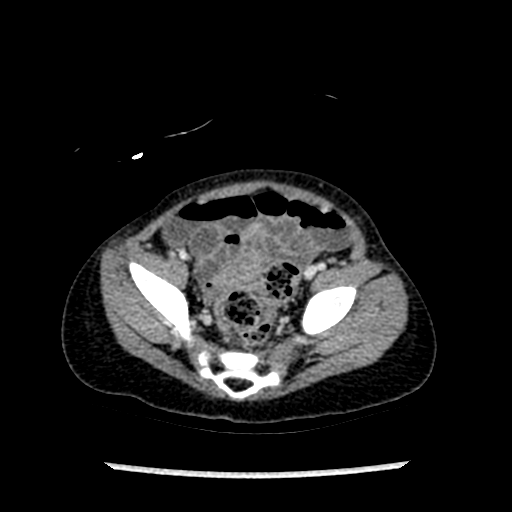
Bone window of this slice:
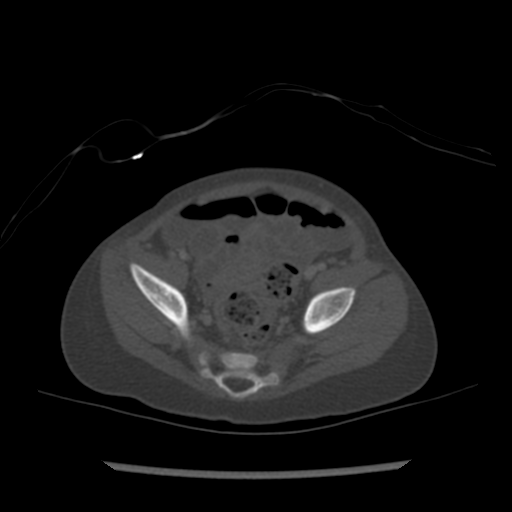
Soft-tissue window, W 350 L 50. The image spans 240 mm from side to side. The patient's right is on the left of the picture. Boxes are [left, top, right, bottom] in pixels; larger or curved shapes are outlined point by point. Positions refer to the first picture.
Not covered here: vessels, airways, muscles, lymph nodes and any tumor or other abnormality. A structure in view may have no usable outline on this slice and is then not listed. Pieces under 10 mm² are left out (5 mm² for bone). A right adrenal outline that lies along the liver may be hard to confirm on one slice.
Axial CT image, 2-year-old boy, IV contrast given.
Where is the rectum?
Outline 234,288 251,291 267,305 271,312 273,318 272,332 269,339 260,346 246,347 242,345 220,317 220,299.
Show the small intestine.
Outline 261,190 275,190 323,209 315,224 315,238 322,253 305,267 290,257 273,257 261,267 255,288 232,286 214,297 203,294 194,276 193,254 185,245 165,243 161,232 163,223 189,202.
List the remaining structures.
Large intestine: outline 278,259 292,261 297,264 302,271 300,290 291,300 282,305 276,305 269,301 260,288 260,278 264,268 267,264; outline 328,211 337,212 341,214 349,224 352,233 352,243 348,248 335,252 324,249 318,243 318,223 321,216
Bones: outline 132,263 140,265 172,285 183,295 187,304 187,326 189,329 187,337 182,335 178,329 174,330 176,326 173,323 165,323 168,320 141,292 132,277 130,270 130,264; outline 231,352 251,354 255,356 257,361 249,370 261,378 272,372 275,372 279,380 278,383 276,385 263,386 257,391 244,397 233,397 219,387 212,378 204,377 201,374 200,371 204,368 208,368 214,376 224,372 229,372 231,370 222,361 221,356 225,353 with a hole 229,375 245,377 250,379 254,384 243,392 235,393 222,382 223,378; [200, 355, 205, 363]; outline 341,286 350,286 355,290 353,301 344,316 336,323 320,332 313,334 307,332 303,326 303,316 309,301 320,292
Skin surface: outline 250,168 293,170 321,178 348,194 371,218 417,288 433,324 436,339 433,366 416,390 390,403 352,413 244,425 177,415 130,398 103,393 86,385 73,372 62,347 61,321 70,287 89,256 110,235 175,190 208,176